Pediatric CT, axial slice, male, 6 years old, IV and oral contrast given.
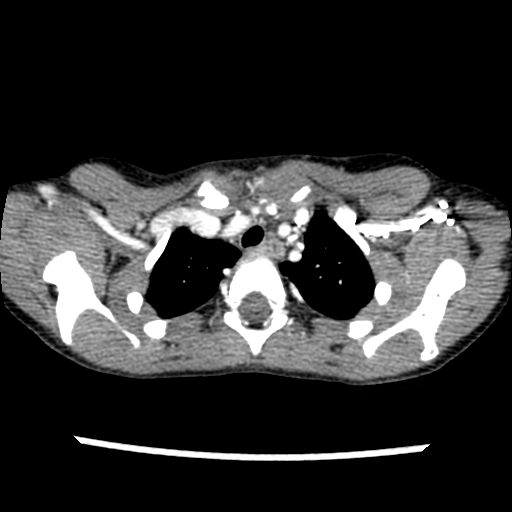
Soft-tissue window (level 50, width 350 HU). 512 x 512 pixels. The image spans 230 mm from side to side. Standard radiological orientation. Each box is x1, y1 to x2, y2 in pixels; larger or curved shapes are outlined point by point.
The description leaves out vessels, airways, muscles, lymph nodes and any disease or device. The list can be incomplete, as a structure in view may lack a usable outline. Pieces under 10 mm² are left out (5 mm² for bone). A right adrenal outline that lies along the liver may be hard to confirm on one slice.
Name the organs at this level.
Right lung, spinal canal, esophagus and left lung.
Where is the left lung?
Outline [318, 211, 323, 211, 358, 247, 373, 277, 371, 298, 348, 318, 330, 317, 314, 309, 280, 270, 283, 262, 295, 263, 301, 259, 305, 233].
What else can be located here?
- Right lung: outline [179, 228, 185, 228, 207, 240, 226, 242, 240, 254, 231, 266, 222, 269, 222, 276, 210, 298, 185, 313, 162, 317, 148, 301, 146, 294, 154, 266, 171, 236]
- Spinal canal: x1=242 y1=294 x2=269 y2=323
- Esophagus: x1=262 y1=237 x2=284 y2=254
- Skeleton: outline [66, 251, 72, 251, 75, 254, 77, 262, 90, 279, 95, 296, 110, 311, 114, 319, 114, 321, 111, 320, 93, 308, 86, 308, 77, 316, 73, 324, 70, 343, 63, 340, 56, 316, 55, 308, 59, 294, 57, 286, 43, 278, 48, 263]; x1=125 y1=331 x2=139 y2=347; x1=127 y1=291 x2=142 y2=313; outline [168, 231, 169, 236, 163, 250, 152, 266, 149, 269, 146, 269, 144, 263, 147, 256]; x1=144 y1=319 x2=165 y2=338; x1=201 y1=184 x2=225 y2=206; outline [259, 257, 266, 258, 279, 276, 285, 294, 281, 309, 287, 319, 280, 328, 266, 338, 255, 354, 244, 337, 224, 321, 224, 315, 233, 309, 226, 301, 226, 297, 236, 272, 243, 263, 251, 262] with a hole [253, 290, 258, 290, 265, 295, 274, 310, 271, 316, 271, 325, 261, 331, 244, 328, 235, 309, 240, 299]; x1=292 y1=288 x2=299 y2=297; x1=294 y1=188 x2=308 y2=199; outline [345, 223, 353, 225, 353, 229, 367, 246, 367, 251, 363, 249, 355, 238, 347, 231, 343, 225]; x1=348 y1=320 x2=372 y2=338; outline [446, 259, 454, 260, 461, 266, 465, 275, 465, 283, 447, 300, 444, 314, 434, 334, 437, 353, 433, 357, 423, 360, 421, 358, 421, 353, 424, 350, 422, 337, 416, 329, 410, 327, 384, 340, 368, 357, 363, 350, 364, 343, 369, 338, 400, 322, 417, 308, 433, 275]; x1=375 y1=281 x2=391 y2=304
- Outer skin contour: outline [368, 153, 392, 153, 411, 158, 446, 178, 491, 194, 510, 212, 510, 299, 470, 346, 432, 373, 372, 386, 349, 386, 256, 373, 159, 380, 115, 377, 86, 369, 58, 354, 24, 326, 1, 300, 1, 207, 10, 192, 23, 182, 48, 177, 84, 160, 102, 157, 124, 160, 152, 170, 171, 171, 230, 158]